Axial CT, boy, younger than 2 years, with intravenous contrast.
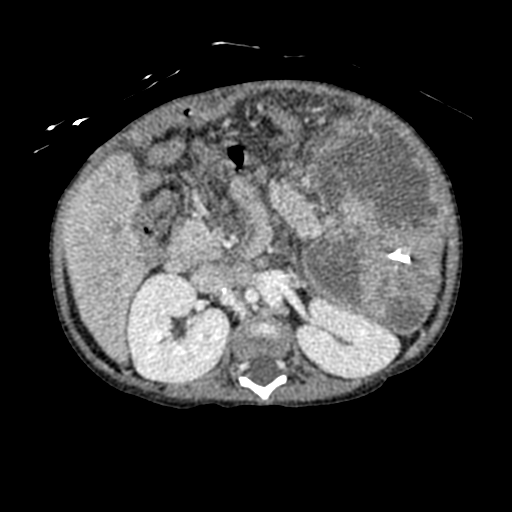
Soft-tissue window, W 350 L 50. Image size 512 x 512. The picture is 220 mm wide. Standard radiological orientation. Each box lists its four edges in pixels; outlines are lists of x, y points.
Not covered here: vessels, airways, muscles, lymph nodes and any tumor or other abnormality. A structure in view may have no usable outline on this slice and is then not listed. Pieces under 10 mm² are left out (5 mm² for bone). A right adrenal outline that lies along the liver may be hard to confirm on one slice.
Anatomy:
[{"structure": "liver", "location": ["outline (118, 150) (130, 152) (137, 165) (140, 204) (130, 218) (130, 226) (147, 265) (127, 308) (125, 364) (113, 361) (85, 324) (66, 266) (63, 241) (66, 217) (78, 191) (96, 167)"]},
{"structure": "small intestine", "location": ["outline (179, 129) (184, 129) (187, 132) (185, 151) (171, 166) (165, 167) (162, 170) (163, 182) (154, 190) (143, 194) (141, 191) (140, 173) (136, 157) (130, 149) (121, 148) (121, 144) (126, 142) (136, 151) (145, 150) (154, 144) (164, 142)", "outline (164, 189) (172, 190) (179, 195) (178, 211) (162, 238) (164, 261) (148, 271) (148, 261) (138, 243) (131, 221) (133, 216) (141, 208) (143, 201) (150, 201) (156, 193)", "outline (195, 136) (208, 144) (216, 143) (220, 138) (241, 141) (260, 157) (270, 173) (265, 184) (259, 185) (258, 189) (268, 207) (280, 218) (282, 222) (280, 225) (273, 227) (264, 224) (247, 233) (242, 210) (228, 196) (229, 185) (219, 177) (210, 176) (204, 179) (196, 174) (195, 169) (200, 162) (191, 149) (191, 141)"]},
{"structure": "large intestine", "location": ["outline (234, 91) (243, 92) (245, 98) (239, 101) (225, 115) (204, 127) (199, 129) (174, 127) (142, 149) (133, 147) (127, 139) (129, 134) (137, 128) (176, 108) (193, 103) (213, 102)", "outline (260, 93) (273, 96) (281, 106) (294, 112) (302, 120) (304, 125) (304, 136) (299, 150) (294, 157) (283, 157) (273, 153) (269, 149) (268, 142) (281, 131) (256, 109) (256, 100)"]},
{"structure": "right kidney", "location": ["outline (161, 273) (185, 278) (196, 293) (195, 302) (187, 314) (169, 317) (169, 333) (175, 340) (183, 339) (208, 308) (222, 311) (228, 320) (227, 339) (219, 360) (204, 375) (188, 383) (148, 379) (135, 369) (132, 360) (128, 341) (130, 307) (143, 284)"]},
{"structure": "duodenum", "location": ["outline (179, 215) (187, 216) (188, 218) (179, 230) (181, 237) (179, 239) (178, 247) (182, 254) (188, 259) (193, 260) (194, 263) (184, 271) (172, 272) (169, 271) (165, 266) (166, 249) (169, 242) (172, 226) (175, 219)", "outline (263, 226) (269, 226) (273, 231) (273, 235) (270, 242) (261, 252) (253, 257) (247, 259) (243, 258) (240, 255) (240, 252) (252, 239) (257, 230)"]},
{"structure": "pancreas", "location": ["left=180, top=215, right=222, bottom=259", "outline (278, 177) (284, 178) (291, 187) (310, 204) (313, 214) (321, 226) (320, 233) (313, 239) (301, 239) (268, 199) (265, 187) (270, 181)"]},
{"structure": "spinal canal", "location": ["left=251, top=356, right=275, bottom=384"]},
{"structure": "left kidney", "location": ["outline (316, 296) (387, 328) (399, 342) (394, 358) (385, 367) (361, 377) (341, 377) (323, 370) (303, 351) (297, 336) (298, 328) (304, 324) (315, 326) (344, 346) (352, 346) (354, 339) (348, 332) (310, 313) (308, 306)"]},
{"structure": "spleen", "location": ["outline (349, 112) (372, 116) (411, 149) (423, 166) (443, 213) (445, 246) (440, 288) (429, 315) (410, 335) (400, 335) (388, 326) (334, 301) (313, 285) (305, 270) (303, 249) (323, 231) (322, 222) (303, 186) (306, 149) (318, 132)"]},
{"structure": "bones", "location": ["left=239, top=375, right=286, bottom=399"]},
{"structure": "skin surface", "location": ["outline (282, 78) (328, 82) (373, 98) (406, 120) (443, 165) (455, 194) (463, 242) (459, 290) (444, 332) (428, 354) (409, 369) (363, 396) (326, 405) (178, 408) (157, 404) (113, 387) (78, 356) (56, 312) (48, 250) (52, 218) (62, 192) (84, 161) (102, 143) (144, 112) (168, 100) (211, 88)"]}]